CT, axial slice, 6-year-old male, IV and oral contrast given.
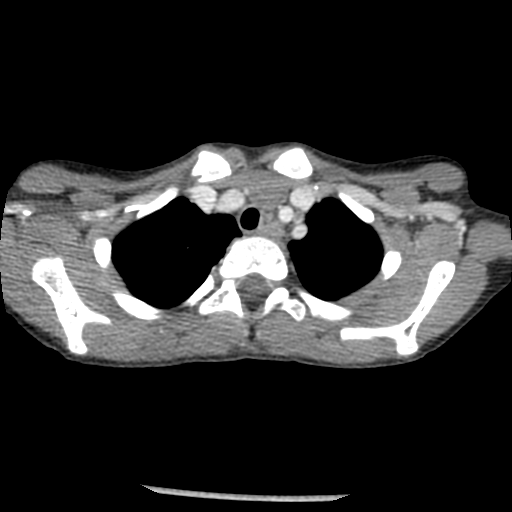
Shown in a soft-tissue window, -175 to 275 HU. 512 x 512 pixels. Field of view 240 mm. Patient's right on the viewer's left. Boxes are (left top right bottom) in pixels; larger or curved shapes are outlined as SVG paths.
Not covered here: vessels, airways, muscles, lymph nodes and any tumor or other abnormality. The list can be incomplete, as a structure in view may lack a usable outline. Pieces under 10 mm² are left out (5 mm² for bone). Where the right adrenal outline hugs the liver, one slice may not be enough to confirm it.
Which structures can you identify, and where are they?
- Right lung: outline M179 197L186 198L206 215L232 216L240 234L231 239L223 255L188 297L170 307H157L137 297L128 288L112 260V245L130 225Z; about 19.7 cm² on this slice
- Spinal canal: outline M254 273L261 274L268 281L269 292L264 303L259 308L255 310H250L243 304L241 300L239 293V284L244 277Z
- Esophagus: (256 221 284 239)
- Left lung: outline M325 198L338 200L369 225L382 247L377 273L361 287L334 300L322 299L303 286L288 248L292 241L306 235L308 212Z; about 14.5 cm² on this slice
- Skeleton: outline M56 257L61 258L68 279L84 305L90 310L105 316L110 321L109 323L86 322L83 325L81 339L87 349L83 353L74 352L69 348L67 336L58 319L50 296L32 278V269L40 259Z; (93 238 110 267); outline M116 292L126 293L157 310L158 311L156 315L158 317L148 320L132 315L127 312L117 302L113 295Z; outline M169 188L176 189L174 197L157 209L140 217L137 216L140 210L146 207L151 201Z; (188 275 213 304); outline M204 150L220 155L229 164L231 171L230 174L216 180L207 182L199 181L198 180L201 176L193 175L192 170L198 160V154Z; outline M252 237L270 240L280 250L287 267L285 277L273 280L253 271L235 277L232 279L240 299L243 315L240 317L228 310L201 313L199 311L200 305L221 287L225 279L220 273V268L232 245L238 240Z; outline M279 287H283L287 290L288 298L290 300L295 299L303 305L305 312L301 319L297 320L287 311L282 309L281 302L276 303L266 313H264L265 301L269 295L276 288Z; outline M294 148L301 149L311 165V173L304 178H291L287 175L280 173L273 167L274 162L281 154Z; outline M301 292H304L324 302H328L344 308L350 312L345 317L335 320H330L319 315H313L309 306L301 296Z; (339 192 374 222); outline M440 261L453 263L454 273L430 310L419 323L415 335L417 344L415 351L408 354H400L396 349V341L388 336H374L369 339H342L340 331L343 328L387 327L399 324L407 319L423 295L431 269Z; (382 250 401 279)
- Outer skin contour: outline M217 142L249 145L295 142L365 162L423 155L448 158L463 170L479 202L510 219V284L431 352L406 363L374 368H334L257 359L163 367L97 366L61 355L34 338L13 318L1 301V208L12 184L23 170L37 162L57 159L119 169H140L162 164L204 144Z